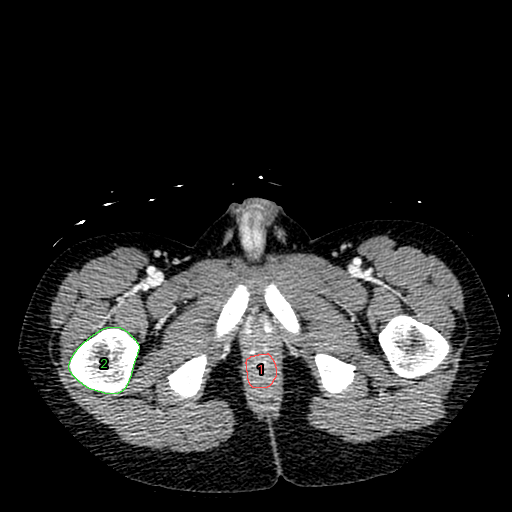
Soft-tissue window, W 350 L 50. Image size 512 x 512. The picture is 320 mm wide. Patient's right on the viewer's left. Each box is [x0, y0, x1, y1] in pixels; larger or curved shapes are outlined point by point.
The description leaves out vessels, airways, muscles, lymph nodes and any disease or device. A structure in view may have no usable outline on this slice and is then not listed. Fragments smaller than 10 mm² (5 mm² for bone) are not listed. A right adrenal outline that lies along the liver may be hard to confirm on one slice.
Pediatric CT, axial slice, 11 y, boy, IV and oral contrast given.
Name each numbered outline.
1: rectum
2: right proximal femur
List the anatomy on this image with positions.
- Right proximal femur: outline 106,327 124,329 139,345 129,381 126,387 118,393 104,393 90,389 79,382 68,369 70,358 76,349 90,336
- Rectum: outline 267,353 271,356 276,365 276,376 272,383 267,387 252,387 247,379 245,363 246,359 250,356
- Left proximal femur: outline 398,315 406,315 431,326 445,338 449,345 449,351 444,359 432,371 415,379 398,376 393,371 378,341 379,332
- Other bones: outline 202,355 204,355 206,358 206,364 204,367 204,372 202,374 202,380 199,385 199,389 194,395 183,397 171,388 168,376 186,362; outline 240,285 244,286 249,294 247,297 247,306 240,317 240,320 228,332 218,336 216,329 217,321 219,319 221,311 235,290; outline 271,284 275,286 290,305 298,324 298,330 296,332 291,332 284,327 267,305 265,299 266,288; outline 318,354 325,354 331,356 346,364 355,367 353,370 354,375 352,381 340,392 332,393 323,386 321,376 319,374 318,367 315,362 315,357
- Skin surface: outline 248,198 270,200 315,235 368,220 422,222 448,236 477,272 497,317 497,337 491,354 475,386 453,417 422,449 392,471 347,485 301,487 281,482 259,491 230,494 156,487 127,476 87,447 58,417 32,379 20,353 20,331 36,286 64,250 87,238 119,232 147,232 179,242 191,242 229,207